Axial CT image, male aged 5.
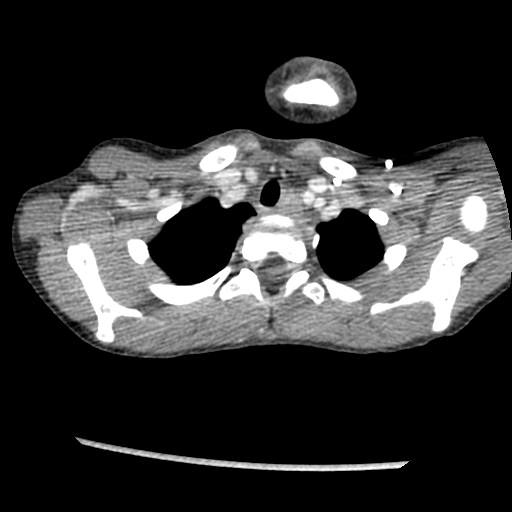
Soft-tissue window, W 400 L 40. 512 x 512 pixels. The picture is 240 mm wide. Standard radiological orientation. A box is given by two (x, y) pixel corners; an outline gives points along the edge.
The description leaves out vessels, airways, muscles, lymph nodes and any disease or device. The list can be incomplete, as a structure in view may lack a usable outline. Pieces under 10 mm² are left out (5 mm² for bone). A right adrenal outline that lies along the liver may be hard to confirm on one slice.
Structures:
The spinal canal is at (258, 255)-(288, 289). The right lung is at outline (207, 194) (225, 206) (248, 201) (254, 207) (255, 214) (243, 226) (231, 257) (222, 269) (198, 283) (173, 283) (151, 259) (147, 242) (162, 224) (183, 207). Left lung: outline (345, 209) (356, 210) (373, 222) (383, 246) (383, 253) (380, 260) (373, 266) (351, 279) (343, 280) (332, 277) (322, 267) (317, 254) (320, 240) (317, 229) (321, 224) (336, 218). Esophagus: (262, 204)-(285, 215). The bones are at outline (80, 243) (88, 244) (93, 252) (98, 268) (98, 275) (107, 294) (120, 305) (137, 310) (141, 314) (140, 317) (117, 316) (111, 323) (111, 329) (114, 335) (111, 341) (104, 341) (96, 335) (98, 331) (98, 317) (83, 288) (81, 280) (67, 260) (68, 248) (71, 245); (127, 239)-(148, 264); outline (226, 267) (228, 267) (230, 271) (211, 296) (206, 296) (187, 304) (177, 305) (168, 303) (157, 296) (149, 287) (152, 284) (193, 286) (211, 278); (157, 201)-(181, 221); (200, 145)-(236, 172); outline (243, 268) (250, 270) (256, 275) (259, 283) (260, 293) (264, 303) (261, 302) (252, 293) (240, 294) (228, 299) (222, 299) (220, 297) (220, 290) (223, 286) (232, 278) (237, 276); (241, 232)-(306, 262); (262, 216)-(292, 227); (284, 79)-(338, 105); (284, 271)-(308, 295); (303, 282)-(323, 303); (312, 235)-(318, 248); (320, 157)-(355, 179); outline (324, 278) (332, 280) (334, 282) (355, 290) (359, 293) (361, 297) (350, 302) (346, 302) (336, 297) (332, 298) (323, 280); (369, 208)-(388, 225); outline (446, 237) (468, 244) (477, 253) (477, 257) (461, 270) (460, 287) (450, 311) (448, 324) (440, 330) (432, 328) (436, 314) (434, 306) (429, 301) (421, 300) (400, 304) (372, 313) (370, 310) (374, 304) (396, 302) (407, 294) (419, 290) (426, 283) (431, 265) (444, 243) (443, 239); (384, 244)-(406, 270); (461, 196)-(487, 231). The skin surface is at outline (300, 55) (314, 55) (337, 64) (353, 83) (353, 104) (323, 130) (337, 143) (379, 156) (405, 154) (457, 138) (473, 138) (486, 148) (510, 208) (510, 288) (455, 333) (417, 347) (386, 353) (348, 353) (297, 345) (268, 345) (179, 357) (141, 358) (103, 351) (78, 337) (42, 301) (16, 261) (12, 224) (21, 198) (36, 185) (70, 170) (97, 145) (114, 138) (134, 138) (179, 147) (229, 130) (250, 130) (276, 136) (289, 133) (291, 126) (267, 99) (266, 85) (279, 65).